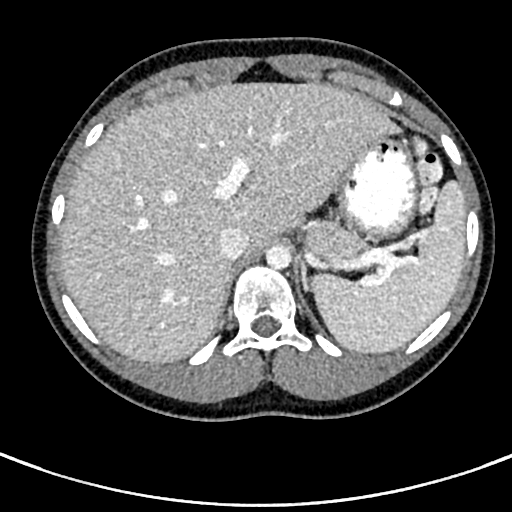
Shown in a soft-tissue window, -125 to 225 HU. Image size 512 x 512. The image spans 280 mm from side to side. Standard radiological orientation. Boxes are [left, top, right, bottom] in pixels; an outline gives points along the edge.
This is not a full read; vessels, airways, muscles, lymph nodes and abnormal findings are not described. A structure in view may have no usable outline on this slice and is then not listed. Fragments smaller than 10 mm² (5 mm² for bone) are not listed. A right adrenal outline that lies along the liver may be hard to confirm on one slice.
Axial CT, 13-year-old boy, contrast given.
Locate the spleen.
Outline 450,179 457,182 463,199 465,253 457,285 447,305 423,331 396,349 361,353 342,346 333,338 320,315 311,277 326,273 360,285 376,286 396,270 414,262 434,220 439,192.
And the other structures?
Liver: outline 247,82 337,88 374,105 400,130 370,140 352,158 317,207 266,245 242,255 233,263 216,321 196,351 166,363 131,359 111,348 97,335 72,299 64,279 61,234 74,175 93,145 125,116 187,92
Spinal canal: [252, 315, 278, 335]
Left adrenal gland: [297, 257, 308, 292]
Pancreas: [304, 219, 370, 260]
Stomach: outline 379,138 397,140 407,147 417,187 417,206 411,221 390,239 373,239 351,228 342,217 336,196 336,187 348,168 365,148
Large intestine: outline 416,135 422,137 427,142 428,146 439,154 443,170 442,176 437,184 438,192 435,202 431,209 423,215 418,214 420,183 416,168 415,156 410,142 410,139
Bones: [52, 195, 64, 223]; outline 64,295 67,296 75,306 97,340 97,342 94,342 89,339 73,322 66,311 62,301 62,297; [86, 124, 102, 145]; [190, 338, 217, 364]; outline 256,267 273,270 284,278 295,305 294,326 311,343 307,350 303,351 291,344 282,344 268,350 244,347 231,355 224,353 224,347 239,331 239,321 234,312 237,283 243,273 with a hole 271,315 282,323 272,336 260,337 250,329 251,321; [316, 335, 341, 356]; [390, 92, 401, 105]; outline 446,312 449,312 449,317 442,328 421,347 411,352 407,352 410,345 418,336 437,318; [441, 135, 460, 164]; [466, 212, 478, 254]
Skin surface: outline 270,36 327,38 364,48 400,68 439,105 475,155 489,191 495,224 495,253 489,283 471,324 453,350 416,385 384,405 335,419 271,415 233,421 192,421 163,415 127,401 97,381 74,358 50,324 36,290 30,251 38,198 54,157 78,119 127,68 147,56 180,44 216,38 263,39